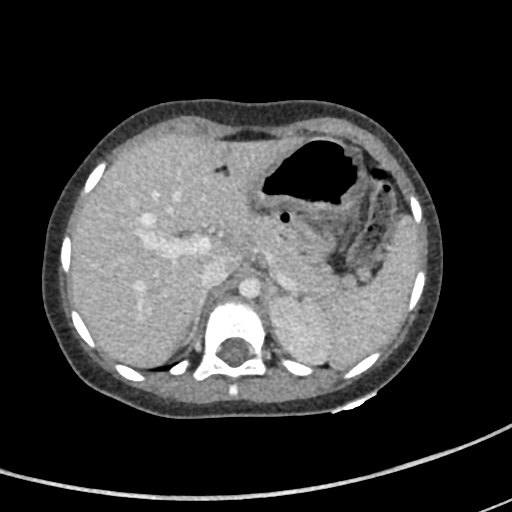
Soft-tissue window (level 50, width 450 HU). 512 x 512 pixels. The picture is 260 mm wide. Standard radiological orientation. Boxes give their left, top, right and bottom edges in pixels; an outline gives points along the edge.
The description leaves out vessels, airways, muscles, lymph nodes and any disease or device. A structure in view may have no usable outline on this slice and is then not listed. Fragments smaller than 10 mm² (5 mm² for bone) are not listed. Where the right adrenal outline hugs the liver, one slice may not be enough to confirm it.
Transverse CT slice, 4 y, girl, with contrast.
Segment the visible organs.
[{"structure": "spinal canal", "location": ["outline (230, 338) (240, 338) (245, 342) (248, 349) (244, 361) (234, 367) (231, 367) (218, 356) (218, 353) (222, 349) (222, 344)"]},
{"structure": "liver", "location": ["outline (166, 135) (224, 144) (303, 139) (270, 162) (249, 185) (246, 200) (252, 222) (251, 239) (236, 267) (228, 273) (219, 256) (205, 263) (197, 307) (175, 349) (161, 363) (144, 367) (126, 363) (109, 354) (88, 328) (74, 297) (73, 242) (82, 208) (107, 171) (130, 150)"]},
{"structure": "spleen", "location": ["outline (405, 214) (412, 218) (415, 225) (417, 264) (401, 321) (385, 344) (355, 363) (336, 369) (330, 363) (333, 330) (325, 311) (346, 291) (369, 285) (381, 272) (392, 247) (397, 223)"]},
{"structure": "stomach", "location": ["outline (309, 138) (330, 138) (341, 142) (357, 155) (365, 169) (366, 186) (361, 202) (345, 223) (333, 232) (294, 211) (255, 213) (249, 204) (248, 192) (256, 179) (276, 160)"]},
{"structure": "pancreas", "location": ["outline (254, 214) (268, 216) (275, 224) (274, 230) (277, 237) (306, 265) (320, 274) (336, 274) (342, 283) (339, 298) (329, 306) (323, 307) (305, 296) (301, 292) (302, 285) (280, 271) (277, 258) (272, 253) (262, 251) (254, 244)"]},
{"structure": "small intestine", "location": ["outline (278, 212) (290, 212) (329, 234) (338, 231) (343, 232) (337, 247) (327, 259) (333, 272) (323, 273) (316, 270) (297, 256) (282, 241) (276, 231) (276, 223) (270, 217) (272, 214)"]},
{"structure": "large intestine", "location": ["outline (372, 165) (385, 169) (393, 181) (397, 202) (394, 231) (389, 248) (378, 264) (353, 268) (346, 264) (346, 255) (354, 238) (366, 223) (370, 196) (367, 169)"]},
{"structure": "right adrenal gland", "location": ["outline (204, 288) (207, 289) (207, 292) (202, 305) (195, 333) (192, 339) (187, 344) (181, 346) (180, 343) (188, 337) (192, 330)"]},
{"structure": "left adrenal gland", "location": ["left=267, top=286, right=278, bottom=300"]},
{"structure": "left kidney", "location": ["outline (279, 295) (305, 298) (315, 303) (324, 312) (331, 331) (331, 349) (323, 363) (310, 365) (299, 361) (279, 342) (269, 314) (271, 301)"]},
{"structure": "bones", "location": ["left=61, top=238, right=70, bottom=270", "left=72, top=312, right=94, bottom=346", "left=85, top=164, right=104, bottom=192", "left=116, top=365, right=143, bottom=381", "left=170, top=361, right=187, bottom=374", "outline (226, 303) (242, 304) (249, 307) (257, 315) (264, 333) (259, 356) (264, 371) (261, 374) (240, 374) (237, 376) (213, 373) (203, 379) (197, 379) (194, 377) (194, 373) (205, 355) (205, 336) (210, 315) (218, 306) with a hole (232, 336) (239, 336) (248, 341) (258, 357) (235, 368) (230, 367) (218, 358) (215, 351) (219, 344) (227, 337)", "left=230, top=386, right=236, bottom=393", "left=283, top=360, right=311, bottom=375", "left=346, top=353, right=378, bottom=377", "left=409, top=272, right=424, bottom=308", "left=411, top=197, right=421, bottom=221"]},
{"structure": "skin surface", "location": ["outline (191, 99) (244, 102) (320, 100) (346, 106) (381, 125) (402, 147) (421, 176) (435, 207) (441, 233) (442, 276) (437, 305) (431, 323) (409, 361) (363, 403) (344, 411) (296, 416) (164, 417) (134, 408) (94, 389) (80, 378) (64, 356) (48, 321) (42, 297) (44, 245) (54, 206) (85, 157) (119, 123) (150, 106)"]}]